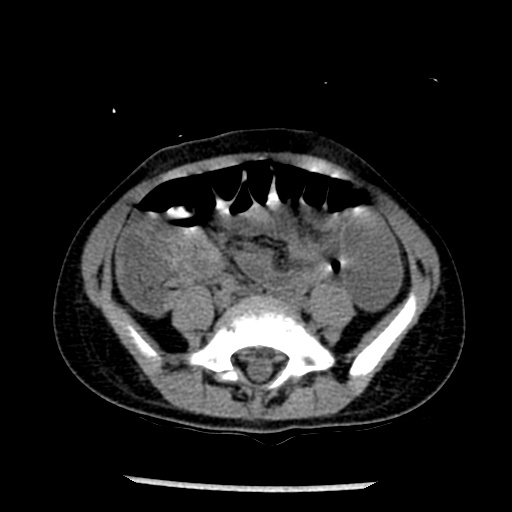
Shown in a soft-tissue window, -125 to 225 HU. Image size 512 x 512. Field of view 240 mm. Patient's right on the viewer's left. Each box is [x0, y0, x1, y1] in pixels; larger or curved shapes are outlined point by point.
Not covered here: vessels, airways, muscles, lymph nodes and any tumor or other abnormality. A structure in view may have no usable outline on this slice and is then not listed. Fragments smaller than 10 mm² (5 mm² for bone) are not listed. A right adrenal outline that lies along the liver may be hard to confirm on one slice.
Pediatric CT, axial slice, 4 y, girl.
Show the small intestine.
Outline 255,157 336,174 355,182 371,195 393,233 403,267 401,288 386,307 378,311 364,310 354,303 341,284 334,281 315,284 300,302 265,291 237,267 233,258 232,235 210,223 211,212 204,206 197,205 192,213 160,218 151,231 128,214 134,200 164,178; 52.6 cm².
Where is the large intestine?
Outline 197,208 209,212 207,230 227,258 228,267 214,279 190,274 191,283 161,317 138,311 120,292 115,274 116,249 126,221 132,220 153,238 161,221 191,216; 17.4 cm².
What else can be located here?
- Bones: [134, 334, 153, 354]; outline 265,314 280,315 292,320 329,354 331,363 323,369 290,375 275,384 289,358 284,352 270,346 250,345 236,350 230,357 231,368 235,374 233,379 226,378 221,371 192,360 218,332 231,331 238,319; outline 410,299 414,301 415,307 413,314 405,327 387,347 379,360 369,371 356,375 353,374 351,369 357,357 392,322
- Skin surface: outline 248,128 311,130 342,142 375,168 445,243 463,292 465,335 451,374 416,409 375,425 303,428 265,435 206,433 137,415 113,405 91,391 66,364 54,333 54,294 68,247 86,217 155,152 180,142